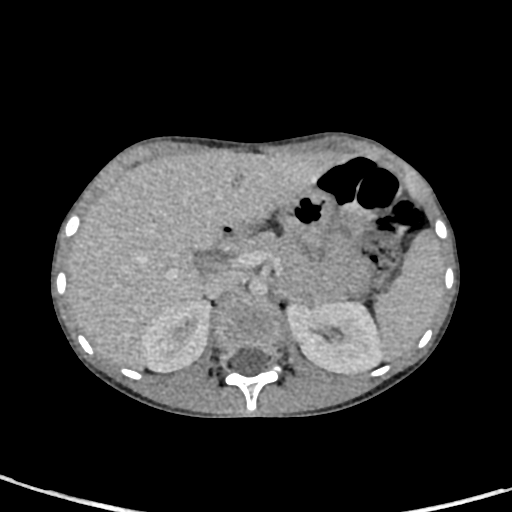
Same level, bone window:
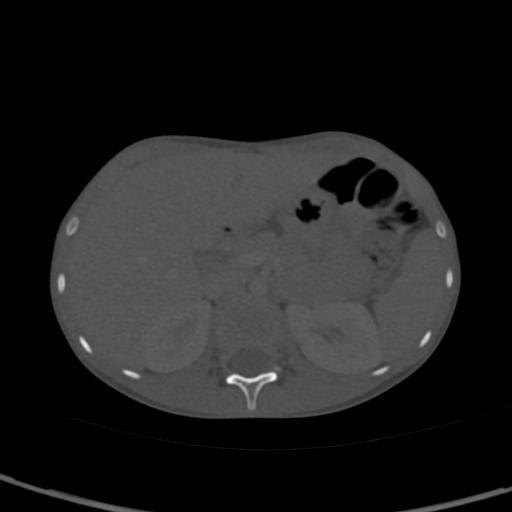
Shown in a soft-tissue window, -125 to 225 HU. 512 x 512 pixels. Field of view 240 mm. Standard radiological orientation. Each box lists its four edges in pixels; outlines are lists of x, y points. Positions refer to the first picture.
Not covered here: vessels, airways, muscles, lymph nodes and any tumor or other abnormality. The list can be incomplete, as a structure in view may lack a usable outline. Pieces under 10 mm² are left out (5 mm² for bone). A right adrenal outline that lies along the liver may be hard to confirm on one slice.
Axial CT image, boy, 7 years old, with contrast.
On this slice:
| Structure | Location |
|---|---|
| Spinal canal | outline (243, 349) (257, 349) (262, 351) (267, 357) (267, 366) (261, 372) (252, 375) (239, 372) (233, 365) (233, 357) (237, 352) |
| Liver | outline (328, 151) (349, 155) (324, 169) (309, 185) (290, 194) (267, 215) (237, 223) (222, 220) (214, 226) (211, 245) (193, 253) (194, 266) (210, 273) (204, 283) (203, 294) (198, 299) (163, 309) (146, 324) (141, 335) (142, 369) (112, 359) (89, 340) (76, 318) (70, 298) (70, 251) (90, 212) (125, 174) (153, 160) (192, 153) |
| Spleen | outline (423, 230) (433, 232) (441, 249) (444, 270) (441, 297) (420, 336) (398, 356) (385, 361) (374, 303) (400, 274) (410, 246) |
| Stomach | left=239, top=220, right=263, bottom=234; outline (305, 191) (324, 194) (331, 198) (334, 205) (325, 239) (314, 250) (300, 243) (280, 217) (280, 209) (283, 203) (290, 196) |
| Pancreas | outline (257, 234) (275, 236) (288, 247) (300, 253) (314, 271) (319, 286) (325, 291) (339, 293) (339, 296) (329, 301) (312, 303) (291, 295) (282, 283) (282, 263) (276, 255) (262, 249) (254, 249) (247, 252) (241, 251) (239, 242) (244, 238) |
| Duodenum | left=214, top=222, right=239, bottom=245 |
| Small intestine | outline (377, 167) (385, 168) (399, 178) (402, 195) (419, 206) (423, 225) (396, 243) (365, 242) (361, 255) (370, 271) (365, 291) (346, 293) (325, 289) (308, 259) (285, 243) (281, 236) (287, 232) (304, 248) (314, 252) (319, 250) (328, 236) (334, 210) (353, 207) (358, 200) (361, 181) |
| Large intestine | outline (354, 156) (366, 156) (371, 158) (376, 164) (359, 181) (356, 188) (355, 203) (350, 206) (339, 206) (330, 195) (317, 189) (315, 182) (324, 171); outline (367, 243) (374, 243) (381, 246) (397, 245) (401, 248) (402, 252) (399, 264) (394, 275) (387, 286) (379, 293) (372, 293) (370, 291) (370, 280) (372, 274) (364, 258) (364, 248) |
| Right kidney | outline (201, 300) (208, 302) (210, 307) (207, 340) (201, 354) (187, 365) (173, 371) (155, 371) (149, 368) (143, 356) (143, 335) (148, 324) (169, 308) |
| Left kidney | outline (336, 301) (357, 302) (371, 316) (379, 336) (382, 356) (370, 369) (339, 373) (320, 367) (304, 354) (294, 338) (286, 315) (289, 305) (298, 303) (315, 307) |
| Skeleton | left=57, top=273, right=65, bottom=293; left=66, top=216, right=78, bottom=235; left=78, top=336, right=92, bottom=353; left=122, top=369, right=140, bottom=379; outline (268, 371) (274, 371) (277, 374) (277, 378) (272, 382) (264, 384) (260, 388) (255, 398) (255, 408) (252, 410) (248, 409) (246, 397) (242, 390) (237, 385) (229, 384) (225, 380) (232, 373) (237, 373) (245, 377) (253, 377); left=372, top=366, right=388, bottom=375; left=419, top=330, right=431, bottom=347; left=436, top=221, right=446, bottom=237; left=445, top=269, right=453, bottom=287 |
| Outer skin contour | outline (321, 132) (354, 134) (383, 146) (401, 158) (427, 181) (450, 223) (459, 262) (459, 288) (447, 327) (429, 356) (406, 377) (365, 401) (337, 411) (299, 417) (214, 418) (172, 413) (122, 393) (90, 371) (76, 355) (60, 326) (52, 301) (50, 275) (59, 228) (91, 179) (122, 150) (149, 138) (194, 136) (264, 141) |